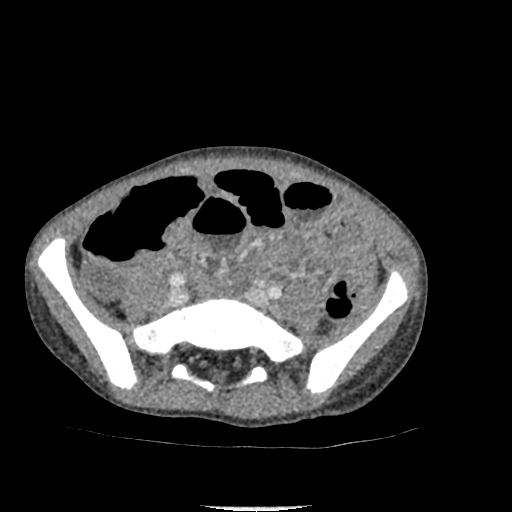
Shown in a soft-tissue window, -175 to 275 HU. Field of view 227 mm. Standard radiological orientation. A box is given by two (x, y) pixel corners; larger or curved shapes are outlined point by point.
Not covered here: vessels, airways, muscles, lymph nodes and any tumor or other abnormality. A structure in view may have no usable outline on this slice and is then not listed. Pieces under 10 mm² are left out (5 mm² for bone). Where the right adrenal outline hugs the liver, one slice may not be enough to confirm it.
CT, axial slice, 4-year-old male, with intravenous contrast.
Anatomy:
The small intestine is at outline (227, 167) (252, 168) (326, 186) (367, 222) (373, 238) (371, 244) (352, 241) (332, 225) (319, 224) (307, 235) (305, 242) (310, 259) (328, 272) (324, 283) (299, 281) (280, 285) (257, 277) (238, 293) (197, 296) (189, 289) (181, 273) (168, 274) (153, 266) (178, 241) (211, 195) (210, 174) with a hole (282, 239) (296, 243) (301, 255) (293, 262) (264, 266) (261, 263) (263, 258). Large intestine at outline (184, 172) (199, 172) (207, 176) (211, 191) (180, 236) (157, 260) (132, 275) (120, 296) (104, 298) (89, 291) (79, 276) (83, 260) (80, 239) (89, 223) (123, 190) (154, 178); (263, 241)-(299, 264); outline (322, 225) (332, 227) (349, 242) (365, 246) (375, 261) (373, 285) (354, 313) (338, 324) (327, 319) (322, 307) (328, 291) (331, 271) (317, 264) (308, 249) (310, 234). The skeleton is at outline (57, 238) (62, 238) (65, 242) (66, 267) (76, 295) (95, 318) (117, 331) (125, 343) (136, 377) (136, 381) (128, 389) (115, 385) (110, 380) (97, 350) (78, 319) (38, 264) (42, 252); outline (212, 299) (236, 300) (262, 313) (298, 338) (302, 344) (301, 351) (275, 361) (260, 347) (253, 345) (213, 349) (181, 341) (162, 353) (151, 352) (136, 343) (133, 336) (135, 328) (173, 311); outline (179, 364) (185, 368) (187, 374) (193, 379) (209, 382) (213, 385) (213, 388) (211, 390) (208, 390) (190, 379) (178, 378) (173, 376) (172, 371); (243, 367)-(266, 383); outline (393, 271) (397, 272) (404, 282) (407, 298) (363, 341) (333, 384) (324, 391) (313, 393) (307, 387) (313, 358) (321, 350) (343, 339) (370, 316) (382, 298). Outer skin contour: outline (224, 146) (276, 148) (310, 158) (352, 180) (379, 199) (416, 240) (423, 255) (427, 278) (421, 330) (401, 370) (365, 405) (338, 415) (263, 427) (149, 415) (116, 405) (96, 393) (52, 353) (38, 334) (26, 302) (25, 265) (30, 246) (41, 228) (60, 211) (110, 182) (182, 152).